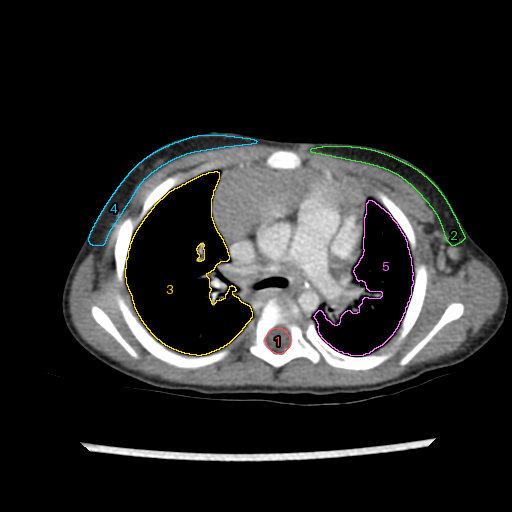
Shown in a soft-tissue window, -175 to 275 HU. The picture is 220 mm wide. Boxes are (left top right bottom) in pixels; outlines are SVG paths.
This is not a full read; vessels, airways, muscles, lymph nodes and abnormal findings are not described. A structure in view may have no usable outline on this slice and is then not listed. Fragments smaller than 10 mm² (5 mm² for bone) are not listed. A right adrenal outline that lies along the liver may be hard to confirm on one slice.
CT, axial slice, female under 2 years old, with intravenous and oral contrast.
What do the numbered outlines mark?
1: spinal canal
2: left breast
3: right lung
4: right breast
5: left lung
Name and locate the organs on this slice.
Spinal canal: (265 328 290 353). Right lung: outline M214 171L219 172V179L211 199V216L229 259L221 261L206 274L211 288L209 297L213 304L224 298L232 285L236 289L232 293L250 306L252 317L229 343L209 353L196 355L173 349L150 332L134 307L126 284L125 268L132 238L154 205L174 188Z. The left lung is at outline M368 200L388 212L405 236L413 284L405 312L393 334L369 353L350 355L338 351L321 337L313 316L321 310L336 325L345 311L358 312L364 297L379 298L382 295L380 291H369L353 272L364 250V217Z. Esophagus: (256 287 279 300). The right breast is at outline M197 135H226L257 141L251 144L187 153L162 165L139 185L110 230L105 243L103 245L90 244L88 237L94 223L128 173L153 152L174 142Z. The left breast is at outline M322 146H351L371 149L392 156L417 169L444 196L465 238L461 242L451 245L446 240L440 221L433 209L409 183L397 174L376 165L310 151L311 148Z. Bones: outline M94 306L99 308L109 318L120 336L134 351L136 354L135 356H133L96 321L92 314V308Z; outline M127 220L131 222L132 232L127 247L121 271V276L119 278L117 275L115 245L117 241V232L120 226Z; outline M120 303L127 308L131 315L146 333L166 351L186 359H200L216 354L223 355L215 361L194 367L179 366L155 356L136 337L119 308Z; outline M168 179H174L176 181L163 195L144 212V202L147 197L156 187Z; outline M270 301L273 302L277 308L279 317L277 322L264 336L262 340L263 344L272 353L281 355L291 345V328L293 326L297 327L301 331L303 339L319 355L316 362L307 357L299 356L279 366H275L252 353L251 348L257 345L256 329L258 322L262 317L264 308Z; (268 151 299 168); outline M309 327L315 330L316 334L324 343L340 354L350 357H384L380 362L374 366L364 370L336 367L330 364L325 359L321 352L308 338L306 332Z; outline M384 197L396 206L406 217L414 235L413 243L383 202L382 198Z; outline M453 303H459L463 306V311L461 315L456 319L449 321L443 325L406 363L403 364L401 362L402 360L428 335L441 319L447 308Z; outline M420 269H422L426 274L424 298L418 316L408 332L403 336L402 334L404 331V322L406 314L412 298L416 282L417 271Z. Skin surface: outline M208 132H233L285 142L355 144L383 150L416 166L439 187L463 226L510 287V304L495 332L484 345L458 363L398 385L347 395H220L162 389L129 377L95 357L73 335L64 315L66 280L90 229L122 179L145 156L174 140Z.